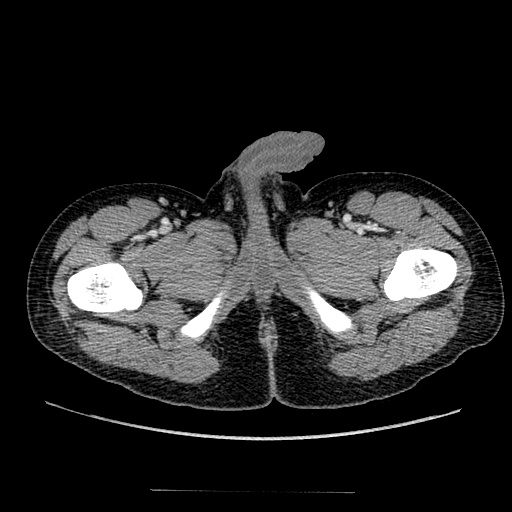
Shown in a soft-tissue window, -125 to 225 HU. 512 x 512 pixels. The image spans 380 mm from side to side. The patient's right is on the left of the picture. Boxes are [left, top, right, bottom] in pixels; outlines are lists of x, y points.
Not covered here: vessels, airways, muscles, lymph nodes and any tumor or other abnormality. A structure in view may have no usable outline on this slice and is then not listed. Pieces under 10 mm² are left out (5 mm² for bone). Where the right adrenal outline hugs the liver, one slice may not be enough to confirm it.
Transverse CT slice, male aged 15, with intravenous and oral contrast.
Structures:
Right proximal femur: outline 108,263 119,263 124,267 136,289 136,302 128,307 103,312 83,309 72,302 66,293 68,280 75,273 82,270. The left proximal femur is at outline 416,249 435,250 449,254 453,258 456,267 452,281 434,293 399,300 390,299 384,294 384,285 397,262 398,255 403,251. Other bones: [131, 293, 142, 309]; outline 216,298 219,298 219,302 217,304 218,307 215,309 215,312 211,317 212,318 208,327 201,334 195,337 183,333 181,329 199,315; outline 311,291 316,293 329,305 346,316 350,321 350,326 340,331 334,331 329,328 322,321 320,314 317,311 310,297 309,293. The skin surface is at outline 280,131 312,132 321,139 319,152 292,176 302,188 310,188 341,174 397,172 425,180 454,198 482,230 497,263 503,290 503,316 494,336 412,389 390,399 341,409 294,409 273,403 240,413 200,411 143,399 122,387 92,377 55,355 38,340 28,317 28,272 40,239 65,208 89,192 120,184 165,184 193,194 203,194 247,146.